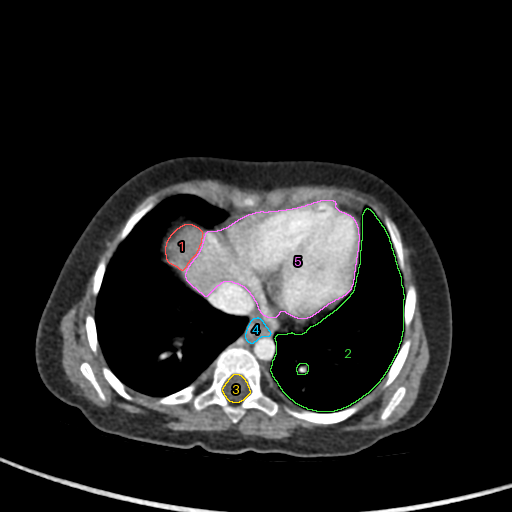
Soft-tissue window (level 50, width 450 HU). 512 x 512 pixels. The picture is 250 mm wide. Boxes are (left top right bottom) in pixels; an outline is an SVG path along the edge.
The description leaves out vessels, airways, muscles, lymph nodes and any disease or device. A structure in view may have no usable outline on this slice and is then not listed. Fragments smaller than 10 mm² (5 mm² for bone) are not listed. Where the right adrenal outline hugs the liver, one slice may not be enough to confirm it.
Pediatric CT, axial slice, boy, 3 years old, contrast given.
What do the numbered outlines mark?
1: liver
2: left lung
3: spinal canal
4: esophagus
5: heart
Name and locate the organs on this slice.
Right lung: outline M179 195L194 196L220 210L222 215L218 220L203 223L189 212L182 211L163 229L155 254V277L161 297L179 312H220L244 318L245 325L187 385L166 395H150L126 384L108 364L98 339L96 306L108 266L128 235L161 202Z with a hole M176 335L186 339L182 360L179 362L172 356L157 363L155 356L168 349L169 339Z
Liver: outline M184 224H192L198 227L203 233L201 243L196 254L189 261L186 267L181 270L167 261L165 254V246L170 235L177 228Z
Heart: outline M320 200L335 201L340 211L353 217L359 241L351 289L312 316L297 318L281 311L276 317H267L260 312L250 293L237 283L224 281L204 296L186 280V270L199 252L207 231L220 230L255 212L291 209Z
Spinal canal: outline M233 374L241 375L247 382L250 390V393L239 402L229 401L222 391L223 386Z
Esophagus: outline M257 317L263 321L271 333L269 336H262L253 343H250L246 340L245 333L250 321L253 318Z
Left lung: outline M366 208L384 227L401 276L404 294L401 341L387 371L368 393L334 411L307 409L290 399L272 376L270 368L276 353L274 338L277 334L305 332L335 310L353 291L360 263L362 214Z with a hole M300 363L308 366L304 374L297 373Z
Bones: outline M84 363L88 364L90 367L95 381L103 395V398L100 396L94 385L82 373L80 367Z; (86 317 96 350); (94 263 104 292); outline M104 369L108 370L120 382L123 386V390L130 398H126L121 395L111 385L104 375Z; outline M150 205V207L133 224L127 233L122 236V233L129 220L135 214Z; (161 387 192 404); outline M232 348L246 350L255 359L259 371V391L277 406L274 414L269 415L257 407H245L243 409L244 413L234 421L228 418L225 408L218 403H208L203 408H196L194 404L195 400L206 392L214 382L219 358L224 352Z with a hole M232 373H241L248 380L252 390L240 409L229 407L221 392L222 384Z; (245 198 253 205); outline M352 408L355 409L352 413L344 419L333 423L311 422L306 419L299 418L291 413L294 412L298 414H330L342 412Z; outline M401 387L405 389L403 396L390 413L383 419L382 415L385 409L392 400L395 393Z; (386 218 402 263); outline M406 342H409V346L403 364L397 375L387 385L386 383L389 377L391 367Z; (405 289 415 323)
Skin surface: outline M187 156L320 160L347 164L375 174L408 203L435 245L451 305V350L447 371L434 404L419 422L362 451L340 458L258 453L224 455L198 449L154 447L113 437L100 431L50 391L38 371L36 336L44 307L73 246L103 203L126 181L154 164Z